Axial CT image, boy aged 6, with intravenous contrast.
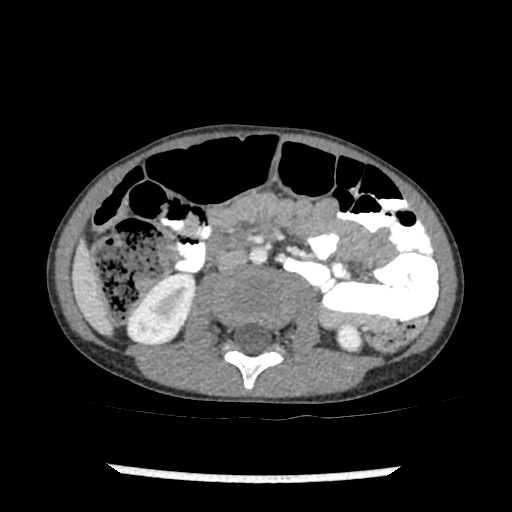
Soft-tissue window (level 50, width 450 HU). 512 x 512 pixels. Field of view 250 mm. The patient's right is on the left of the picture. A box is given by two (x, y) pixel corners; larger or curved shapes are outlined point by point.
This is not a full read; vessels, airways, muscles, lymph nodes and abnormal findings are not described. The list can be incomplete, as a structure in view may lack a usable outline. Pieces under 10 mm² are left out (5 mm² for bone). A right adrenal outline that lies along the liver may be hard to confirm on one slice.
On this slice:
Liver at outline (82, 234) (95, 284) (111, 326) (111, 337) (100, 333) (89, 323) (78, 307) (74, 296) (72, 269) (76, 249). Large intestine at outline (262, 131) (333, 152) (337, 156) (333, 189) (322, 197) (301, 198) (291, 195) (273, 180) (227, 203) (204, 206) (176, 196) (147, 174) (127, 191) (124, 208) (128, 214) (153, 222) (169, 234) (174, 251) (173, 267) (140, 298) (125, 323) (120, 327) (114, 326) (92, 262) (92, 213) (95, 207) (130, 168) (138, 163) (143, 166) (144, 157) (152, 152) (221, 134) (243, 135); outline (422, 316) (427, 316) (427, 321) (423, 327) (407, 344) (397, 351) (393, 353) (384, 353) (373, 348) (370, 345) (371, 339) (382, 330). Small intestine: outline (341, 154) (369, 162) (387, 174) (421, 220) (435, 256) (438, 276) (437, 296) (427, 313) (377, 331) (347, 322) (327, 329) (318, 318) (318, 304) (323, 298) (319, 288) (300, 274) (282, 267) (288, 257) (304, 261) (317, 261) (319, 258) (308, 244) (294, 238) (285, 228) (265, 232) (255, 224) (234, 225) (227, 232) (229, 249) (225, 253) (207, 261) (198, 271) (179, 271) (170, 232) (155, 221) (131, 213) (125, 205) (130, 189) (146, 180) (180, 200) (200, 207) (222, 206) (244, 195) (264, 191) (292, 201) (315, 203) (336, 188). Right kidney: outline (176, 274) (189, 274) (194, 281) (191, 305) (180, 329) (174, 337) (166, 342) (141, 343) (135, 341) (128, 333) (128, 321) (133, 311) (158, 283). The duodenum is at (229, 235)-(242, 246). Left kidney at (336, 324)-(362, 352). The bones are at outline (229, 351) (237, 351) (251, 358) (257, 357) (266, 352) (274, 351) (281, 356) (282, 360) (277, 364) (268, 366) (263, 369) (255, 377) (251, 388) (247, 388) (244, 386) (244, 378) (240, 369) (236, 365) (226, 361) (224, 358) (224, 356). Skin surface: outline (213, 127) (324, 134) (354, 146) (383, 166) (410, 179) (426, 193) (453, 236) (463, 271) (463, 296) (457, 320) (441, 350) (426, 366) (391, 387) (338, 403) (227, 403) (184, 399) (142, 387) (100, 367) (73, 345) (54, 314) (46, 276) (50, 245) (68, 208) (96, 176) (113, 164) (176, 134).